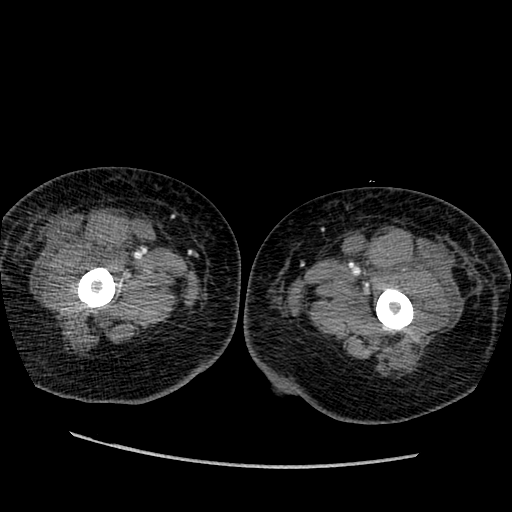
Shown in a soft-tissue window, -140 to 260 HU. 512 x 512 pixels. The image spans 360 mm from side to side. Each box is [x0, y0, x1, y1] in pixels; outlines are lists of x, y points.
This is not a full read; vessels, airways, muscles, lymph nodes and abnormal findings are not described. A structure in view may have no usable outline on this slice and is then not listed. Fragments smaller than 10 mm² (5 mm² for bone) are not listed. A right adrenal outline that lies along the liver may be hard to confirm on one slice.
Transverse CT slice, 12 y, female, with intravenous contrast.
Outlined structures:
Upper right femur: [78, 268, 114, 307]
Upper left femur: [376, 289, 412, 328]
Body surface (skin): outline 102,166 157,172 198,191 217,208 229,225 246,264 287,214 325,194 364,186 387,186 422,192 452,204 483,228 510,266 510,295 495,344 477,383 455,403 410,421 385,425 349,423 330,417 300,399 284,399 273,394 243,339 237,335 204,371 174,391 144,403 87,403 44,391 34,382 24,363 1,295 1,220 23,196 44,182 68,172